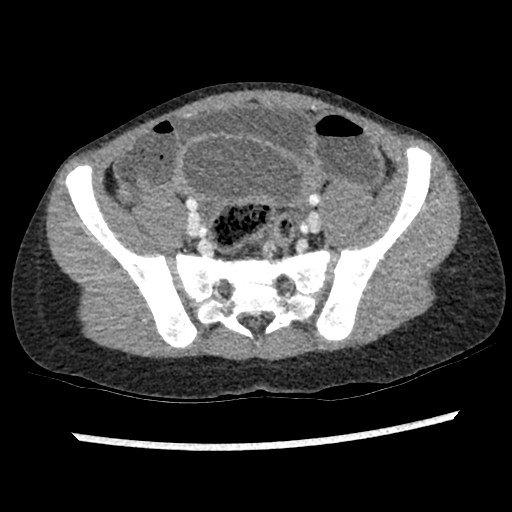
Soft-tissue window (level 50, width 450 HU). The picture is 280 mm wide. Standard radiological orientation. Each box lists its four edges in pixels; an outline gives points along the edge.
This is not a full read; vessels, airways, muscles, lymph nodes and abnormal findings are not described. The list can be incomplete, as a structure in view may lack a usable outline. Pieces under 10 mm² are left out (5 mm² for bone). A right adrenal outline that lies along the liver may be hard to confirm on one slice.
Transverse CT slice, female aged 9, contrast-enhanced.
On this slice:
Small intestine: outline (323, 111) (348, 116) (369, 133) (386, 166) (378, 189) (334, 183) (295, 207) (280, 206) (262, 197) (209, 201) (171, 190) (156, 191) (132, 204) (123, 203) (118, 197) (114, 159) (158, 120) (173, 119) (173, 135) (178, 149) (210, 134) (240, 134) (274, 146) (308, 169) (316, 165) (312, 139) (318, 116); 48.5 cm²
Large intestine: outline (256, 199) (273, 204) (279, 212) (287, 214) (291, 218) (295, 227) (293, 240) (288, 245) (280, 247) (274, 243) (268, 232) (250, 239) (235, 253) (225, 254) (219, 251) (212, 243) (208, 233) (208, 222) (212, 214) (224, 204); 10.1 cm²
Urinary bladder: outline (248, 103) (312, 108) (315, 121) (310, 150) (314, 164) (307, 167) (269, 141) (232, 131) (206, 133) (181, 147) (178, 145) (175, 127) (181, 114); 14.5 cm²
Bones: outline (78, 166) (88, 166) (91, 169) (91, 185) (97, 206) (116, 239) (136, 255) (160, 255) (165, 259) (175, 290) (196, 330) (194, 338) (187, 345) (175, 347) (161, 336) (137, 285) (83, 223) (66, 185) (66, 177); outline (321, 250) (329, 254) (329, 260) (323, 283) (312, 294) (315, 304) (311, 313) (268, 332) (266, 330) (275, 317) (271, 311) (242, 311) (236, 319) (249, 335) (230, 329) (220, 321) (201, 321) (198, 303) (185, 290) (176, 269) (179, 254) (223, 262) (266, 260) (275, 263) with a hole (282, 273) (295, 282) (298, 290) (288, 299) (280, 297) (271, 284) with a hole (221, 278) (233, 285) (234, 292) (229, 300) (217, 302) (211, 297) (211, 289); outline (413, 147) (424, 150) (431, 157) (429, 184) (424, 201) (407, 227) (376, 264) (357, 304) (350, 332) (342, 339) (327, 339) (319, 332) (317, 321) (330, 294) (340, 254) (343, 250) (367, 247) (387, 231) (402, 200) (408, 175) (406, 153)
Skin surface: outline (236, 82) (293, 83) (332, 92) (417, 130) (443, 151) (483, 213) (503, 267) (506, 284) (503, 311) (496, 327) (484, 341) (438, 365) (388, 383) (353, 384) (307, 394) (256, 392) (204, 400) (162, 399) (111, 389) (49, 371) (27, 354) (18, 339) (12, 317) (12, 276) (26, 229) (61, 164) (86, 144) (168, 100) (200, 88)